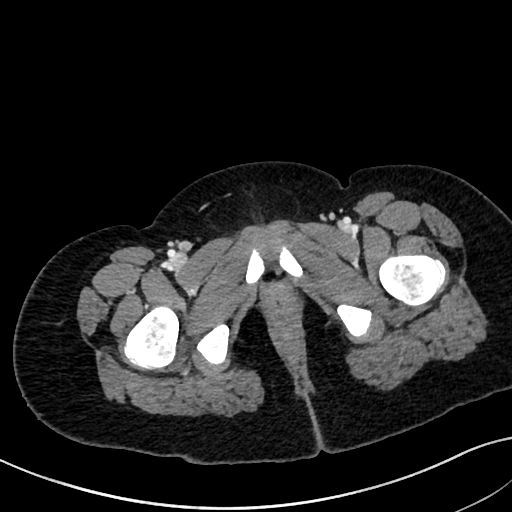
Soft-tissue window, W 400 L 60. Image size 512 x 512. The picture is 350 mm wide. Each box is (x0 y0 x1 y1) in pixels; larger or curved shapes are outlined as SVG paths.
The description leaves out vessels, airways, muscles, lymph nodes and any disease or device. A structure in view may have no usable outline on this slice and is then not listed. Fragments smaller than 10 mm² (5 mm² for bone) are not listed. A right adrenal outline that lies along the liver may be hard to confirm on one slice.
Axial CT image, 10 y, girl, with contrast.
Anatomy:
- Right proximal femur: outline M157 307H165L174 312L178 320V336L175 355L172 361L165 366L154 368L132 361L126 354L125 342L132 328L148 312Z; 11.9 cm²
- Left proximal femur: outline M413 255L436 258L442 262L445 269V278L440 288L429 300L419 305H410L396 298L383 287L379 279V269L384 261L393 257Z; 12.4 cm²
- Other bones: (197 324 229 364); (246 250 264 283); outline M283 247L292 255L300 266L302 270L301 275L294 276L281 266L280 254Z; (337 305 371 336)
- Skin surface: outline M263 161L305 164L341 179L373 166H429L465 180L510 216L511 388L374 445L284 463L199 465L181 459L83 445L44 424L22 396L14 373L12 346L26 295L45 264L63 247L91 232L111 226L146 225L181 190L208 174L239 164Z